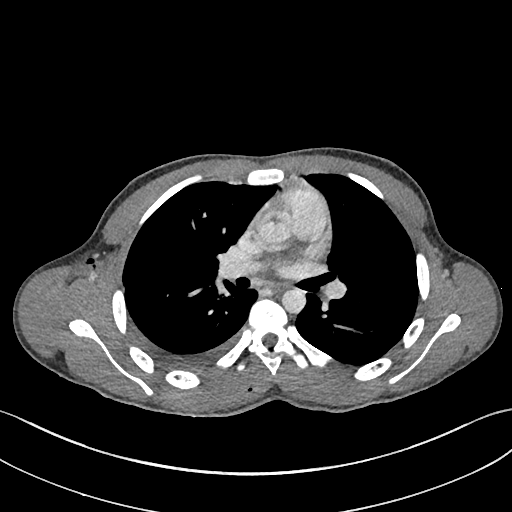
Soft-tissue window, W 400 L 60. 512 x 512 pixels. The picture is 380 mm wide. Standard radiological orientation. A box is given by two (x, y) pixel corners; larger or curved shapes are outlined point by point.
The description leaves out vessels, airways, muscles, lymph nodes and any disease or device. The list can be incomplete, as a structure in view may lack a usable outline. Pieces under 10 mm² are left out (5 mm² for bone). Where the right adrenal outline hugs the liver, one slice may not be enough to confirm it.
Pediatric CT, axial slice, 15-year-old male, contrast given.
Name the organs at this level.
Right lung, heart, spinal canal, esophagus, thymus and left lung.
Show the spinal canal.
At (262, 333)-(277, 346).
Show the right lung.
Outline (201, 182) (272, 186) (275, 190) (235, 241) (214, 256) (217, 272) (213, 285) (217, 300) (230, 296) (225, 283) (235, 286) (239, 278) (247, 279) (247, 288) (257, 293) (247, 318) (232, 335) (213, 347) (195, 353) (176, 353) (155, 343) (136, 324) (126, 304) (126, 286) (122, 277) (130, 247) (144, 223) (168, 199) with a hole (202, 286) (205, 287) (198, 294) (186, 297) (188, 291); 90.9 cm².
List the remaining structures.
Heart: outline (296, 187) (311, 188) (325, 201) (330, 221) (329, 244) (316, 261) (302, 269) (282, 274) (267, 273) (242, 256) (240, 242) (256, 214) (267, 202) (279, 193); 32.9 cm²
Esophagus: (266, 282)-(286, 293); 1.1 cm²
Thymus: (280, 177)-(306, 188); 1.1 cm²
Left lung: outline (311, 174) (344, 176) (376, 196) (405, 231) (415, 255) (417, 303) (411, 321) (395, 343) (366, 363) (346, 363) (336, 359) (307, 341) (296, 327) (296, 319) (306, 306) (309, 293) (298, 284) (330, 271) (328, 255) (334, 238) (330, 206) (324, 194) (308, 180) with a hole (336, 274) (348, 289) (341, 299) (330, 302) (328, 316) (321, 318) (321, 303) (309, 292) (316, 291) with a hole (333, 323) (347, 325) (357, 331) (335, 328); 81.0 cm²
Bones: outline (76, 319) (82, 319) (87, 322) (105, 346) (112, 359) (124, 371) (134, 377) (139, 378) (152, 391) (151, 394) (147, 394) (137, 382) (123, 374) (112, 363) (103, 348) (95, 340) (90, 337) (79, 336) (75, 334) (70, 329) (69, 324) (70, 322); (112, 291)-(126, 333); outline (132, 347) (138, 348) (151, 358) (153, 363) (153, 370) (150, 373) (144, 371) (132, 359) (130, 355) (130, 348); outline (194, 176) (200, 176) (200, 178) (188, 183) (168, 197) (141, 223) (140, 222) (142, 216) (149, 207) (164, 192) (172, 186); (166, 370)-(199, 388); outline (264, 299) (271, 300) (283, 309) (287, 318) (282, 326) (285, 330) (288, 327) (294, 327) (306, 342) (329, 356) (329, 359) (322, 366) (313, 364) (304, 351) (292, 341) (290, 343) (294, 351) (293, 354) (302, 356) (307, 364) (306, 366) (300, 367) (294, 357) (285, 351) (276, 352) (274, 347) (278, 336) (270, 331) (261, 338) (261, 343) (267, 350) (262, 355) (280, 358) (274, 374) (261, 358) (254, 351) (250, 351) (247, 346) (230, 365) (226, 367) (218, 365) (218, 360) (236, 345) (245, 330) (248, 329) (252, 332) (254, 330) (249, 322) (250, 313) (252, 307); (238, 364)-(243, 369); (248, 169)-(283, 184); outline (351, 173) (365, 178) (371, 182) (380, 191) (382, 197) (378, 196) (360, 183) (352, 179) (349, 176) (349, 174); outline (382, 358) (387, 358) (390, 361) (389, 366) (382, 373) (368, 380) (360, 380) (355, 376) (355, 374) (361, 367); outline (453, 313) (459, 316) (459, 324) (451, 331) (440, 334) (433, 341) (424, 356) (408, 372) (398, 380) (393, 383) (390, 383) (389, 381) (391, 378) (405, 371) (419, 358) (444, 320) (450, 314); outline (419, 318) (423, 320) (422, 330) (416, 340) (409, 347) (406, 347) (403, 340) (404, 334) (409, 326); (416, 254)-(429, 299)
Skin surface: outline (308, 148) (343, 148) (379, 156) (396, 164) (417, 183) (429, 203) (441, 236) (453, 248) (481, 265) (499, 291) (499, 329) (491, 344) (478, 357) (427, 389) (395, 401) (374, 403) (349, 411) (320, 411) (285, 401) (269, 401) (233, 415) (196, 417) (153, 411) (106, 397) (50, 370) (23, 347) (13, 319) (14, 302) (20, 287) (38, 268) (79, 247) (91, 235) (109, 204) (134, 178) (189, 156) (269, 156)